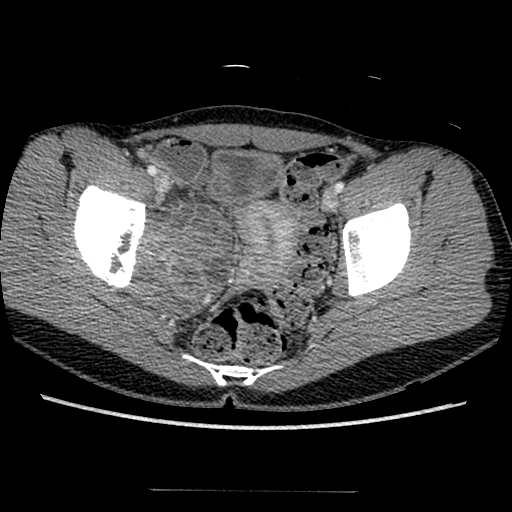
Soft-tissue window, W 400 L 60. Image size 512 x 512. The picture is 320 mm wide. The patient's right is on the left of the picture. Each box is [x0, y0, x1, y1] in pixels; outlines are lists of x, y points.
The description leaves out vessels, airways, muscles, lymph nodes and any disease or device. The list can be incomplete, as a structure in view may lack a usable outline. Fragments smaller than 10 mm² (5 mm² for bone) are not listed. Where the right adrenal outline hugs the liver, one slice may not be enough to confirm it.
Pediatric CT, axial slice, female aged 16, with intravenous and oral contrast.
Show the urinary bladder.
Outline 221,149 252,151 276,156 282,163 277,181 265,194 258,197 241,201 216,199 209,190 213,176 211,162 214,152; about 12.3 cm² on this slice.
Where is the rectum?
Outline 238,299 256,302 289,336 286,352 276,361 269,364 212,362 192,353 189,340 194,331 227,303; about 18.8 cm² on this slice.
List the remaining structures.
- Large intestine: outline 170,137 191,140 200,144 205,149 207,153 208,170 203,185 186,185 176,181 156,159 153,150 154,143 158,139; outline 311,151 338,154 349,164 339,179 324,181 318,186 319,208 332,228 335,249 309,316 299,328 289,332 262,305 261,297 286,278 296,247 297,223 279,195 284,169 293,157; about 37.2 cm² on this slice
- Uterus and cervix: outline 254,201 274,201 289,212 294,226 293,248 289,263 277,281 262,285 245,285 237,281 235,274 248,248 236,228 234,212 240,206; about 16.3 cm² on this slice
- Skeleton: outline 91,185 144,204 144,228 138,240 129,283 123,287 111,285 95,275 82,259 76,245 73,230 79,198; outline 184,355 191,356 202,362 213,364 216,366 242,366 250,368 253,370 251,372 253,376 258,373 257,370 261,370 272,366 281,367 272,369 259,375 250,384 244,383 244,381 247,379 245,376 238,377 234,375 223,374 221,377 225,381 225,383 223,385 220,385 206,367 183,357; outline 396,203 405,207 410,229 410,245 404,266 385,285 353,296 348,290 343,229 351,219
- Outer skin contour: outline 226,104 308,114 376,138 441,146 468,160 488,183 510,229 510,297 492,344 447,371 396,393 346,407 310,412 258,412 232,406 200,408 152,403 96,385 23,346 12,331 1,298 0,232 1,213 12,178 30,138 41,130 63,124 135,124 195,108